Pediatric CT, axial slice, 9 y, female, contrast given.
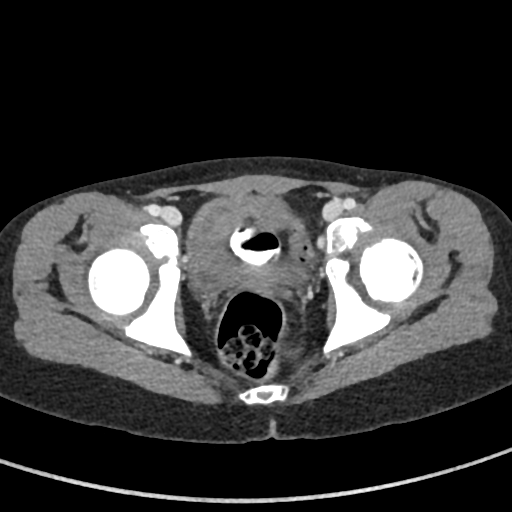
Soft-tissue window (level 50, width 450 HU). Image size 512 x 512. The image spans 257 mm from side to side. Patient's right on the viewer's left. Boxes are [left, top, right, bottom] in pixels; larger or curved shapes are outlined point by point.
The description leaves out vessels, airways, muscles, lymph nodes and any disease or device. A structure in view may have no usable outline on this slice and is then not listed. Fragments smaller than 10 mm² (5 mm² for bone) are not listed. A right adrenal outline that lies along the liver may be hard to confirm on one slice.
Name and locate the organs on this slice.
- Small intestine: outline 239,208 262,212 287,212 292,208 296,212 286,230 286,255 294,264 307,268 310,275 304,284 292,290 290,297 279,297 248,287 230,291 228,286 236,278 234,274 201,265 202,240 227,213; about 16.7 cm² on this slice
- Large intestine: [287, 217, 315, 266]; about 2.6 cm² on this slice
- Urinary bladder: outline 257,195 278,196 285,201 288,209 286,211 263,211 242,206 230,210 220,218 213,229 201,239 199,264 206,270 229,274 234,278 214,296 201,299 190,286 188,274 190,257 186,246 188,230 196,211 201,204 211,198 230,196 246,199; about 8.1 cm² on this slice
- Rectum: outline 243,289 276,298 285,313 278,367 267,382 252,381 234,373 222,363 215,350 215,332 221,311 230,295; about 13.2 cm² on this slice
- Right femoral head: outline 110,250 128,250 136,254 147,268 148,282 142,301 135,309 126,313 115,313 103,309 94,301 90,293 88,282 90,268 98,256; about 7.9 cm² on this slice
- Left femoral head: outline 384,239 396,239 408,244 418,254 422,264 422,273 417,287 406,297 397,301 388,301 371,296 359,271 360,258 365,249 374,242; about 8.0 cm² on this slice
- Other bones: outline 147,224 166,226 177,238 176,262 179,281 173,316 177,332 188,349 187,354 150,345 126,333 126,327 147,310 155,297 160,287 159,269 168,260 165,256 156,257 148,248 140,232 141,228; [241, 386, 284, 403]; outline 332,258 343,260 348,264 345,274 347,284 367,306 386,314 389,320 383,327 373,333 326,351 325,345 336,320 336,301 326,273 326,265; [327, 218, 370, 252]
- Outer skin contour: outline 244,156 304,157 422,174 473,190 510,214 510,388 444,413 358,435 335,439 260,441 232,447 153,441 63,420 1,399 1,225 46,198 88,184 189,162